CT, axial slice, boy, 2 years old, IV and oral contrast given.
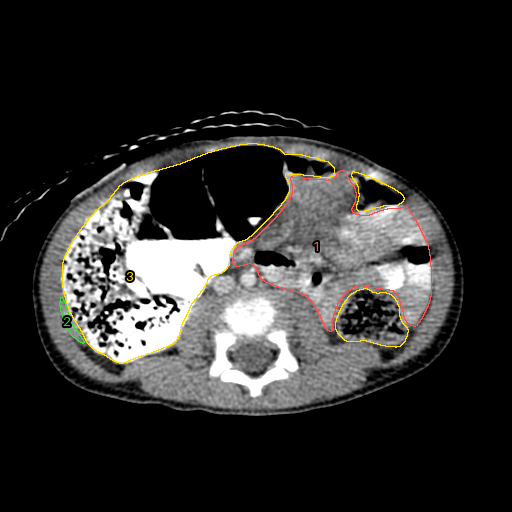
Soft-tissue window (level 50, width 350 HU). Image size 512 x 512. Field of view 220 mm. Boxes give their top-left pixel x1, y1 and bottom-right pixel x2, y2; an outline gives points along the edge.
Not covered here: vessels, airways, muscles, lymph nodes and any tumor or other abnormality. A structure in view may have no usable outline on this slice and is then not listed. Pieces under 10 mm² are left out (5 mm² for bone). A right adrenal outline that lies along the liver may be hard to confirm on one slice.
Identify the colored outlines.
1: small intestine
2: liver
3: large intestine
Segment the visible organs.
| Label | Position |
|---|---|
| Liver | outline [60, 297, 63, 298, 71, 322, 83, 339, 83, 343, 73, 337, 66, 329, 60, 311] |
| Large intestine | outline [247, 143, 264, 144, 285, 154, 302, 154, 328, 161, 334, 167, 334, 173, 330, 177, 285, 174, 289, 183, 285, 200, 251, 236, 233, 247, 227, 268, 207, 280, 191, 304, 179, 336, 172, 344, 123, 363, 93, 349, 73, 319, 62, 287, 62, 262, 81, 227, 123, 182, 207, 152]; outline [363, 288, 377, 293, 389, 293, 397, 301, 400, 318, 408, 329, 405, 341, 400, 346, 385, 346, 365, 340, 346, 341, 337, 333, 335, 321, 342, 304, 351, 293]; outline [352, 171, 374, 178, 394, 188, 403, 195, 403, 201, 398, 205, 384, 205, 364, 211, 358, 211, 356, 209, 359, 195, 358, 187, 351, 176] |
| Small intestine | outline [340, 170, 345, 171, 355, 188, 353, 212, 368, 215, 406, 206, 427, 242, 431, 296, 415, 326, 404, 319, 400, 302, 392, 290, 358, 285, 338, 302, 332, 330, 329, 331, 306, 296, 265, 282, 250, 263, 236, 266, 232, 262, 234, 250, 254, 238, 285, 205, 292, 193, 291, 176, 327, 180] |
| Bones | outline [259, 298, 269, 302, 274, 310, 273, 320, 261, 333, 234, 334, 234, 342, 225, 351, 225, 357, 231, 364, 230, 369, 240, 371, 250, 379, 256, 380, 274, 368, 281, 349, 268, 338, 268, 335, 273, 331, 280, 330, 285, 333, 287, 349, 297, 368, 294, 371, 285, 368, 287, 377, 264, 384, 259, 394, 253, 396, 246, 385, 223, 381, 219, 375, 211, 375, 210, 369, 216, 359, 216, 335, 233, 330, 224, 317, 226, 309, 238, 301, 246, 304] |
| Skin surface | outline [278, 135, 309, 137, 356, 152, 413, 184, 437, 207, 457, 245, 463, 276, 459, 318, 441, 353, 413, 375, 367, 395, 320, 409, 281, 415, 226, 415, 134, 403, 92, 393, 63, 376, 48, 357, 38, 333, 32, 282, 42, 244, 73, 197, 115, 164, 160, 146, 190, 139, 249, 141] |